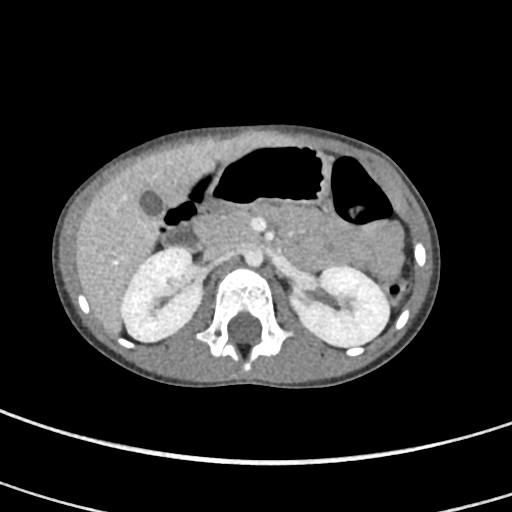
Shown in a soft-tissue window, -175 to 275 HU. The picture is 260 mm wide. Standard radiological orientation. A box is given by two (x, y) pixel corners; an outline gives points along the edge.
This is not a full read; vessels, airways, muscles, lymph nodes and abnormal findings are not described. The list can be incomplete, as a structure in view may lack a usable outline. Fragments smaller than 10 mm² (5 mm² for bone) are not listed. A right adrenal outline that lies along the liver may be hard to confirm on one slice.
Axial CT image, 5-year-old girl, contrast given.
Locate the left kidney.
Outline (338, 266) (353, 268) (371, 279) (384, 294) (389, 306) (387, 321) (379, 333) (369, 341) (352, 347) (332, 345) (314, 334) (302, 323) (288, 298) (292, 290) (300, 290) (339, 311) (341, 306) (338, 299) (320, 284) (322, 272).
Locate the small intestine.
Outline (269, 203) (312, 206) (355, 227) (397, 221) (403, 231) (404, 253) (399, 275) (382, 280) (367, 269) (344, 263) (326, 266) (317, 272) (299, 269) (276, 249) (276, 234) (269, 227) (263, 210) (263, 205) with a hole (301, 227) (306, 229) (304, 234) (291, 238) (286, 235) (290, 229).
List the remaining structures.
- Spinal canal: outline (240, 314) (247, 314) (252, 316) (259, 323) (260, 328) (258, 334) (252, 341) (247, 343) (237, 341) (230, 335) (228, 330) (228, 323)
- Liver: outline (245, 133) (289, 136) (297, 142) (259, 145) (216, 159) (213, 169) (202, 173) (185, 192) (185, 199) (177, 204) (168, 205) (153, 187) (145, 188) (137, 196) (139, 210) (147, 218) (155, 220) (157, 234) (150, 250) (125, 284) (118, 306) (119, 331) (112, 335) (92, 309) (78, 270) (76, 238) (92, 199) (111, 179) (140, 160) (174, 148) (221, 142)
- Gallbladder: outline (148, 189) (155, 191) (163, 201) (163, 212) (159, 216) (150, 217) (146, 215) (140, 208) (138, 198) (144, 191)
- Stomach: outline (263, 146) (303, 146) (317, 150) (327, 169) (327, 186) (322, 201) (259, 201) (232, 205) (213, 199) (212, 185) (221, 169) (236, 158)
- Pancreas: outline (255, 206) (261, 209) (262, 214) (252, 217) (250, 220) (250, 226) (259, 234) (260, 240) (258, 242) (242, 242) (233, 244) (212, 243) (220, 227) (220, 218) (222, 215) (227, 212) (247, 210)
- Duodenum: outline (210, 214) (215, 215) (218, 218) (219, 224) (213, 237) (203, 250) (194, 252) (182, 245) (164, 246) (162, 244) (162, 236) (173, 227) (199, 216)
- Large intestine: outline (210, 172) (214, 172) (215, 176) (211, 182) (208, 193) (210, 199) (218, 204) (219, 212) (201, 213) (181, 221) (163, 232) (160, 235) (158, 242) (157, 239) (159, 229) (157, 221) (168, 209) (183, 203) (186, 200) (187, 194) (194, 183) (202, 176); outline (341, 155) (356, 157) (381, 186) (393, 207) (394, 216) (392, 218) (376, 220) (364, 225) (354, 225) (337, 216) (332, 205) (329, 170) (335, 158); outline (406, 260) (408, 260) (411, 263) (413, 287) (410, 294) (395, 307) (390, 302) (382, 287) (385, 283) (397, 280) (400, 277) (404, 262)
- Right kidney: outline (174, 247) (187, 249) (191, 263) (173, 281) (170, 292) (177, 295) (195, 282) (201, 286) (201, 299) (192, 315) (176, 331) (156, 341) (140, 341) (129, 333) (122, 319) (121, 305) (125, 290) (139, 266) (148, 257)
- Bones: (78, 296)-(89, 312); (119, 339)-(133, 347); outline (235, 270) (253, 272) (267, 283) (276, 323) (285, 333) (290, 333) (281, 342) (275, 354) (268, 356) (259, 354) (251, 359) (253, 348) (262, 340) (262, 325) (260, 320) (246, 308) (240, 309) (231, 317) (226, 327) (228, 338) (225, 344) (233, 347) (237, 359) (229, 354) (214, 355) (209, 344) (197, 337) (212, 324) (219, 286) (224, 278); (347, 347)-(363, 356); (396, 310)-(408, 328); (415, 244)-(425, 265)
- Skin surface: outline (257, 123) (303, 125) (343, 134) (378, 149) (404, 172) (429, 210) (439, 244) (439, 281) (425, 321) (407, 345) (384, 364) (357, 378) (324, 387) (286, 388) (250, 384) (187, 387) (154, 381) (122, 367) (80, 334) (58, 295) (52, 267) (52, 244) (56, 224) (66, 202) (101, 166) (146, 140) (193, 127)